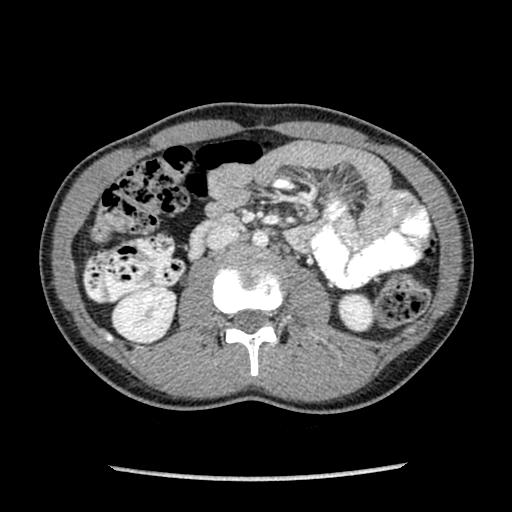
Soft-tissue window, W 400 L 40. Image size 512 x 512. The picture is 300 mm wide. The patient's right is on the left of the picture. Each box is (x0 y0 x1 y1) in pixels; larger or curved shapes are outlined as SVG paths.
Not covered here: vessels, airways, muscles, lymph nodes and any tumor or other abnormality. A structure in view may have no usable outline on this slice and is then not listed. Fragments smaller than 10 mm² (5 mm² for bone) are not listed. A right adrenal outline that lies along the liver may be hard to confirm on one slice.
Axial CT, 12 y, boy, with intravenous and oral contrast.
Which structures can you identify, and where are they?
[{"structure": "large bowel", "location": ["outline M175 144L187 147L192 154V166L182 182L190 202L178 215L168 218L159 215L157 231L174 237L173 258L184 262L185 271L169 286L154 284L134 289L108 304L90 299L83 286V270L88 257L98 248L121 244L141 235L118 231L111 235V241L106 245L91 241L90 230L102 190L129 167Z", "(374 271 431 328)", "(423 233 436 264)"]},
{"structure": "right kidney", "location": ["outline M155 286L168 288L175 295L176 303L171 323L164 335L156 341L151 343L129 341L112 325V312L124 296Z"]},
{"structure": "small bowel", "location": ["outline M244 137L260 141L266 151L304 139L344 144L375 154L391 172L389 185L409 190L427 210L430 232L421 251L422 259L410 267L379 275L357 289L341 290L326 279L311 253L298 251L281 236L284 230L317 219L324 210L318 198L330 190H338L342 194L354 218L361 214L367 200V188L358 172L346 161L331 170L282 165L275 172L299 184L298 191L293 193L269 188L252 181L249 185L252 194L246 205L207 217L204 208L214 200L211 197L197 199L184 186L190 172L203 171L195 163L193 152L207 142Z"]},
{"structure": "duodenum", "location": ["outline M228 213H234L237 215L243 223L245 230L244 231L234 229L227 225H219L214 227L209 231L205 237V249L203 253L196 259L190 260L187 256L189 247V236L196 225L202 221L209 220Z"]},
{"structure": "vertebral canal", "location": ["(235 309 266 332)"]},
{"structure": "left kidney", "location": ["(338 293 374 331)"]},
{"structure": "bone", "location": ["outline M232 256L252 259L271 270L281 294V302L277 307L270 310L244 308L233 313H226L215 305L213 300L214 280L220 265Z", "outline M267 326H270L273 329L276 336V340L274 342L263 341L258 346L257 374L252 375L248 349L241 342L228 343L225 339L226 331L228 329H238L246 334H254L259 329Z"]},
{"structure": "body surface (skin)", "location": ["outline M217 102L302 103L350 114L414 145L435 163L457 192L473 244V274L465 307L448 337L428 361L386 397L356 410L326 414L301 413L257 401L192 411L163 409L133 399L106 383L75 353L60 332L44 296L39 250L46 214L64 179L77 164L101 147L176 112Z"]}]